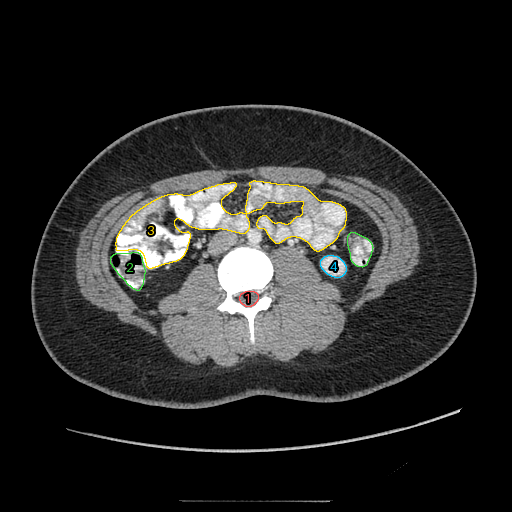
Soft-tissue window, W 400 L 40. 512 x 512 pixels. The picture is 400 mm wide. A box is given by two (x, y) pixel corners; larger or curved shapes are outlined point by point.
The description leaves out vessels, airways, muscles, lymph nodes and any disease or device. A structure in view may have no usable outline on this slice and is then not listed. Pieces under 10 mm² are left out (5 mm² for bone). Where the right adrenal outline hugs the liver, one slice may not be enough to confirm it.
Axial CT, girl, 16 years old, with intravenous and oral contrast.
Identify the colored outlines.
1: spinal canal
2: large intestine
3: small intestine
4: left kidney
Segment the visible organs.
- Spinal canal: outline (245, 291) (254, 291) (258, 294) (257, 301) (251, 306) (245, 306) (239, 300) (240, 294)
- Small intestine: outline (253, 180) (303, 186) (321, 201) (340, 204) (346, 211) (344, 227) (332, 243) (319, 251) (295, 236) (275, 243) (263, 228) (257, 227) (258, 218) (266, 215) (275, 223) (287, 224) (302, 213) (303, 202) (267, 202) (261, 209) (246, 214) (249, 228) (245, 233) (221, 228) (198, 229) (177, 218) (175, 226) (182, 232) (188, 231) (190, 238) (184, 255) (176, 261) (148, 268) (139, 250) (116, 250) (116, 237) (122, 226) (132, 214) (151, 201) (167, 194) (189, 195) (217, 184) (235, 182) (236, 186) (221, 200) (221, 205) (231, 214) (245, 213) (249, 182)
- Large intestine: outline (131, 252) (140, 253) (145, 269) (143, 284) (139, 290) (136, 290) (128, 285) (110, 263) (110, 257) (113, 254); outline (350, 232) (355, 232) (367, 238) (372, 244) (373, 247) (371, 255) (367, 264) (362, 267) (355, 265) (350, 259) (350, 253) (347, 245) (347, 236)
- Left kidney: outline (327, 255) (337, 256) (344, 262) (346, 266) (346, 271) (342, 276) (331, 276) (321, 268) (320, 260)
- Skeleton: outline (240, 247) (255, 248) (263, 252) (271, 262) (273, 270) (271, 278) (260, 290) (242, 290) (231, 295) (234, 301) (246, 308) (251, 308) (265, 296) (271, 299) (268, 307) (258, 311) (254, 317) (253, 339) (250, 338) (247, 318) (242, 313) (237, 311) (231, 314) (218, 308) (227, 297) (227, 292) (221, 288) (218, 279) (218, 267) (226, 255)
- Outer skin contour: outline (239, 104) (294, 106) (352, 122) (396, 148) (446, 198) (463, 225) (473, 251) (475, 295) (461, 331) (429, 365) (389, 387) (345, 401) (303, 401) (275, 395) (252, 395) (210, 407) (178, 409) (146, 405) (104, 393) (70, 376) (49, 355) (34, 322) (32, 274) (44, 230) (74, 179) (102, 150) (135, 128) (180, 112)